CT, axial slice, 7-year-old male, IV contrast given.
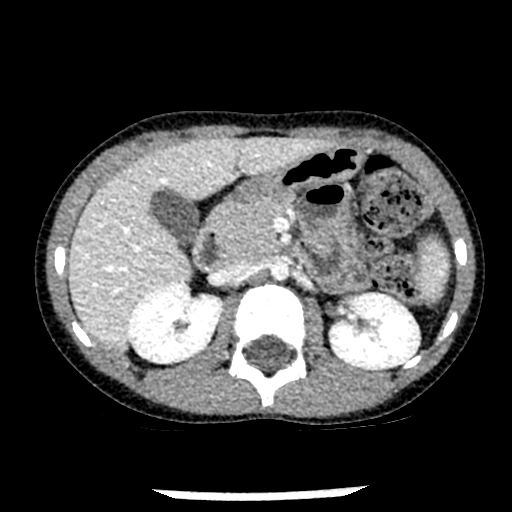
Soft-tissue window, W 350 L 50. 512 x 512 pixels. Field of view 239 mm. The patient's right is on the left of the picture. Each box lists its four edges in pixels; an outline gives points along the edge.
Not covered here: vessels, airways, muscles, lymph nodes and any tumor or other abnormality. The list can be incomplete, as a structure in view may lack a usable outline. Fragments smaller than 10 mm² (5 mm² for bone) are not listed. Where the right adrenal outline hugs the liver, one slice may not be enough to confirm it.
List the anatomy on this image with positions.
- Liver: outline (249, 137) (315, 139) (331, 142) (333, 146) (312, 151) (264, 175) (241, 172) (231, 183) (197, 200) (167, 185) (155, 187) (147, 201) (147, 213) (177, 241) (191, 268) (191, 276) (187, 280) (158, 284) (134, 301) (125, 321) (125, 353) (101, 344) (87, 331) (74, 308) (68, 275) (72, 236) (92, 196) (121, 169) (156, 150) (201, 139)
- Right kidney: outline (178, 281) (189, 286) (193, 297) (197, 293) (219, 297) (222, 300) (221, 311) (210, 340) (198, 354) (175, 363) (151, 362) (136, 353) (127, 340) (130, 313) (142, 296) (159, 286)
- Gallbladder: left=149, top=187, right=198, bottom=243
- Large intestine: left=180, top=244, right=193, bottom=265; outline (373, 154) (391, 157) (426, 189) (433, 202) (431, 215) (393, 242) (397, 252) (409, 251) (413, 255) (422, 302) (417, 307) (409, 306) (388, 291) (376, 289) (362, 256) (357, 185) (367, 158)
- Duodenum: left=192, top=227, right=224, bottom=272; left=290, top=238, right=315, bottom=260
- Pancreas: outline (266, 199) (276, 200) (286, 213) (275, 215) (270, 220) (281, 247) (280, 253) (270, 259) (225, 267) (226, 244) (215, 227) (204, 223) (205, 219) (215, 206) (224, 202) (250, 204)
- Stomach: outline (344, 146) (356, 146) (363, 153) (364, 161) (359, 170) (345, 180) (323, 181) (303, 187) (295, 193) (286, 207) (275, 197) (250, 202) (225, 199) (245, 180) (267, 176) (315, 152)
- Spinal canal: left=245, top=337, right=289, bottom=369
- Small intestine: outline (332, 182) (341, 184) (348, 195) (356, 229) (357, 256) (369, 279) (369, 287) (366, 289) (325, 293) (305, 267) (316, 256) (317, 249) (316, 244) (309, 237) (302, 236) (298, 230) (294, 221) (293, 202) (301, 190)
- Left kidney: outline (365, 291) (379, 292) (394, 298) (417, 322) (419, 345) (414, 354) (399, 365) (377, 370) (355, 367) (341, 360) (330, 345) (328, 333) (332, 324) (348, 320) (343, 300)
- Spleen: left=416, top=230, right=450, bottom=305
- Skeleton: left=54, top=247, right=65, bottom=274; left=72, top=322, right=91, bottom=346; outline (266, 284) (290, 291) (301, 305) (304, 336) (299, 351) (304, 362) (305, 376) (280, 386) (273, 393) (272, 403) (265, 406) (254, 385) (249, 380) (232, 375) (229, 370) (240, 341) (234, 327) (240, 302) (249, 290) with a hole (263, 333) (276, 334) (293, 345) (299, 353) (290, 366) (269, 379) (248, 365) (241, 354) (241, 347) (246, 342); left=404, top=356, right=420, bottom=367; left=440, top=312, right=457, bottom=339; left=455, top=239, right=466, bottom=264
- Outer skin contour: outline (188, 110) (367, 112) (386, 118) (414, 134) (449, 169) (465, 194) (479, 229) (484, 259) (483, 293) (477, 319) (465, 345) (445, 372) (420, 396) (387, 415) (351, 423) (312, 425) (267, 419) (178, 423) (142, 414) (118, 403) (91, 384) (63, 356) (42, 319) (34, 277) (37, 239) (54, 195) (74, 167) (112, 135) (150, 116)